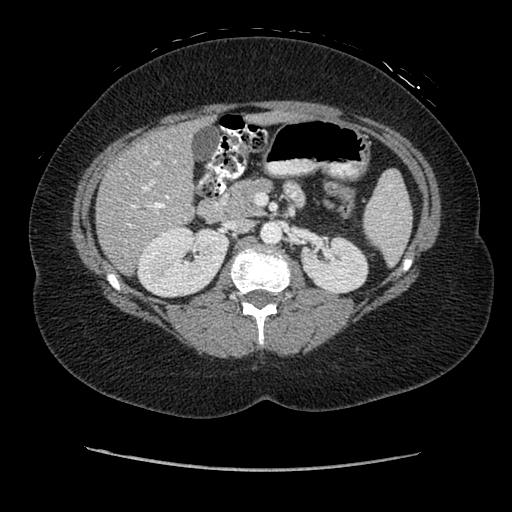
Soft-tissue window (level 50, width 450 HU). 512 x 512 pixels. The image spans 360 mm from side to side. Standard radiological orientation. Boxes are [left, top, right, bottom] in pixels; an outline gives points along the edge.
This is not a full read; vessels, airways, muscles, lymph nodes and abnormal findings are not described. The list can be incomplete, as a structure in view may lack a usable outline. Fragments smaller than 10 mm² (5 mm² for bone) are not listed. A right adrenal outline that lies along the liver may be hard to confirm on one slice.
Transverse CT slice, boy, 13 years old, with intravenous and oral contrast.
On this slice:
[{"structure": "spinal canal", "location": ["[249, 289, 270, 305]"]},
{"structure": "liver", "location": ["outline 213,114 216,114 215,119 197,127 189,139 193,218 152,237 142,248 133,275 123,274 106,257 96,232 96,199 105,172 125,150 142,138", "[245, 111, 312, 124]"]},
{"structure": "gallbladder", "location": ["[191, 124, 219, 160]"]},
{"structure": "spleen", "location": ["outline 390,168 394,168 400,173 411,206 409,236 399,259 391,267 387,264 382,253 370,243 364,229 366,206 381,175"]},
{"structure": "stomach", "location": ["outline 310,118 350,126 365,139 370,158 360,179 343,181 330,177 319,169 307,175 287,178 272,177 266,173 263,160 276,131 284,124"]},
{"structure": "pancreas", "location": ["[226, 178, 272, 219]"]},
{"structure": "duodenum", "location": ["[196, 191, 229, 223]"]},
{"structure": "small intestine", "location": ["[282, 180, 306, 208]", "[322, 198, 335, 209]"]},
{"structure": "large intestine", "location": ["outline 228,112 239,113 246,122 265,128 268,144 263,151 249,154 242,173 235,179 229,179 225,188 216,198 201,198 196,194 194,188 206,172 204,165 216,152 220,138 224,133 218,125 218,119 221,114", "outline 325,179 342,184 348,184 355,188 354,208 353,213 350,217 344,218 339,215 338,206 341,201 339,198 328,195 325,192 323,186 323,181"]},
{"structure": "right kidney", "location": ["outline 175,227 184,227 193,233 201,229 212,229 223,234 229,242 219,269 204,287 185,295 163,297 150,292 142,285 137,266 145,247 159,234"]},
{"structure": "left kidney", "location": ["[301, 237, 367, 292]"]},
{"structure": "bones", "location": ["[108, 274, 119, 289]", "[231, 249, 289, 293]", "outline 244,302 250,303 258,309 261,309 268,304 275,305 276,312 274,314 267,315 264,319 262,343 260,343 258,339 259,334 256,319 252,315 245,314 243,312 242,304", "[403, 259, 411, 269]"]},
{"structure": "skin surface", "location": ["outline 255,34 290,36 325,44 381,68 411,90 450,134 475,178 479,195 479,230 493,265 493,295 485,329 467,355 439,377 408,391 340,409 306,411 262,401 229,415 187,418 151,411 104,395 79,380 57,360 46,345 36,321 32,299 34,264 28,226 32,201 42,174 80,116 127,72 185,44"]}]